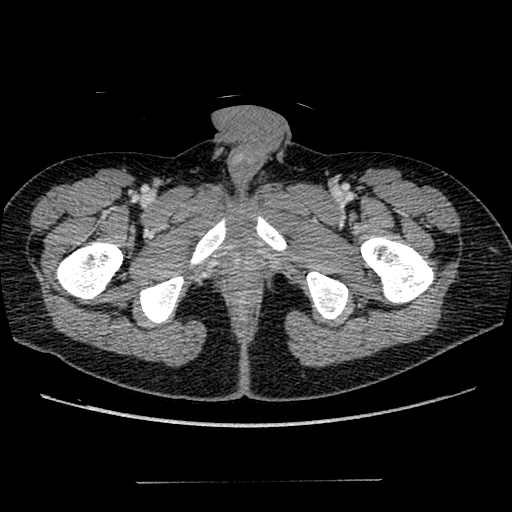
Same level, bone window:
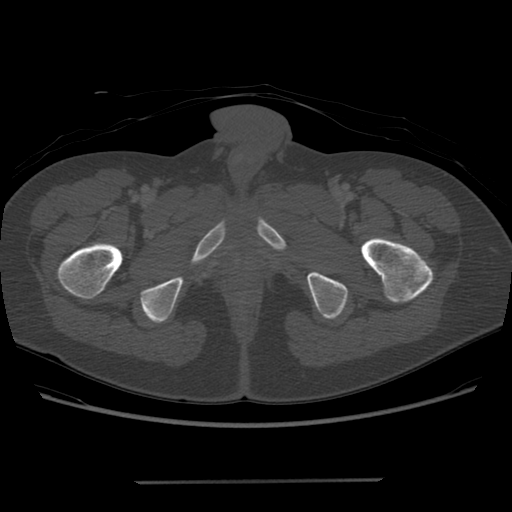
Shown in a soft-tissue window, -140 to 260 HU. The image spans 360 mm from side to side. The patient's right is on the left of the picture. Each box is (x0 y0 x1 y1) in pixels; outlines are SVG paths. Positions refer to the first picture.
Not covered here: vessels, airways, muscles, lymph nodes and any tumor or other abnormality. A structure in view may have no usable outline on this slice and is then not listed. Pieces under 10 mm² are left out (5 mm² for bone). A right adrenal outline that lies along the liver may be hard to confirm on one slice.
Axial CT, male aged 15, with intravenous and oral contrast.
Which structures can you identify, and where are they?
| Label | Position |
|---|---|
| Rectum | (235 294 253 312) |
| Upper right femur | outline M101 244L115 246L122 256L121 264L97 295L88 299L77 297L63 288L58 282V268L62 261L80 248Z |
| Upper left femur | outline M371 238H385L406 245L420 255L433 272V278L427 287L407 301L395 302L388 299L384 294L381 277L361 254L362 245Z |
| Remaining bones | (140 276 183 323); outline M222 220L224 222L225 233L224 238L219 245L220 246H218L209 255L199 262H193L191 260L192 256L200 240Z; outline M259 217L270 225L283 238L285 241V246L283 249H274L258 234L256 228L258 225Z; (306 271 348 318) |
| Body surface (skin) | outline M233 104H254L276 112L300 144L318 152L398 154L435 166L462 183L510 236V295L499 324L403 375L354 393L303 403H261L249 399L194 403L158 399L98 381L51 355L21 344L12 332L1 296L0 271L1 216L18 189L45 168L75 156L99 152L172 156L208 138L213 130L214 114Z |